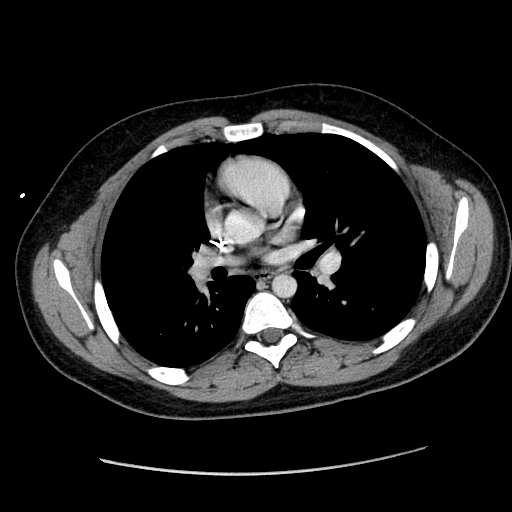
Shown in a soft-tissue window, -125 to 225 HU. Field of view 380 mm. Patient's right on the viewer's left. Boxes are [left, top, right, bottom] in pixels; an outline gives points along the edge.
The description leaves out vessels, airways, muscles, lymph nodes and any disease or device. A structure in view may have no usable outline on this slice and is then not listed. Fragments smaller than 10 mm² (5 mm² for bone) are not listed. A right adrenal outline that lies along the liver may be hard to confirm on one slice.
Axial CT, 16 y, male, IV contrast given.
Outlined structures:
- Right lung: outline 216,142 229,144 231,150 205,174 203,180 203,219 209,238 193,248 189,253 191,264 182,268 197,291 191,306 196,306 203,296 207,308 210,308 209,283 215,281 212,271 218,267 225,270 227,278 248,276 255,283 255,288 243,306 237,330 218,351 198,363 171,367 145,357 119,327 102,281 102,247 116,203 132,177 147,162 176,148
- Heart: outline 240,154 259,156 279,166 291,179 303,205 301,224 294,239 283,249 261,259 242,259 222,252 214,245 206,224 206,190 220,165
- Left lung: outline 284,134 334,134 358,143 397,175 413,199 425,235 421,283 408,311 380,335 370,339 334,337 309,327 292,307 298,289 294,273 306,272 330,292 337,287 332,275 342,266 342,252 334,242 319,254 310,267 297,267 301,256 322,244 317,237 304,236 306,205 302,188 277,161 256,153 232,153 239,142 with a hole 336,215 339,229 350,226 347,234 333,234 with a hole 361,229 366,231 365,234 348,248 349,237
- Esophagus: [253, 270, 271, 280]
- Spinal canal: [263, 328, 279, 341]
- Skeleton: outline 55,260 60,261 68,271 71,289 77,301 87,314 92,325 91,328 88,326 77,302 71,294 59,284 54,270; outline 97,284 101,287 103,291 107,306 117,328 117,341 115,342 104,329 96,309 95,287; [149, 367, 187, 384]; [154, 146, 166, 155]; [224, 124, 261, 140]; [243, 292, 291, 333]; outline 288,334 295,336 296,341 286,349 280,358 277,367 265,357 245,348 246,344 251,341 257,342 262,347 268,348 271,346 276,346 280,343 282,338; [302, 332, 310, 337]; outline 323,124 346,130 367,140 384,152 392,160 394,166 390,165 371,149 351,137 331,131 323,131; outline 406,320 413,321 413,325 406,335 395,345 376,353 374,351 385,343 386,334; [424, 244, 437, 289]; outline 462,198 465,198 467,200 467,225 458,237 453,255 451,273 450,276 447,277 446,273 450,262 452,250 454,248 456,215 459,203
- Outer skin contour: outline 311,83 348,86 395,104 469,155 493,181 510,221 510,282 496,311 477,338 452,360 396,387 309,409 229,419 190,421 139,413 102,397 54,368 35,345 24,321 16,288 15,261 18,244 29,221 74,155 107,127 149,108 184,100 233,96